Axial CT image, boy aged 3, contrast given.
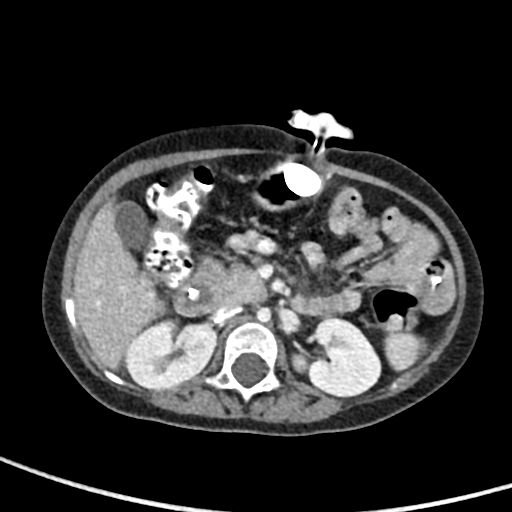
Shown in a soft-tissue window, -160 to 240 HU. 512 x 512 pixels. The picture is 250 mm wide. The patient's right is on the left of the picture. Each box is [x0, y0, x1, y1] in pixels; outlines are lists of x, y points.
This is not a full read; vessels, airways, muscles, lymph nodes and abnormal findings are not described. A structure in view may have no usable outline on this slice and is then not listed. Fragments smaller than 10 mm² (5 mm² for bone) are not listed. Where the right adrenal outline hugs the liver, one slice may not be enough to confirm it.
Outlined structures:
[{"structure": "liver", "location": ["outline 113,196 111,221 115,233 135,261 140,284 162,302 165,309 161,316 130,340 116,369 107,367 91,349 75,307 76,271 86,236 98,211"], "area": "19.4 cm²"},
{"structure": "gallbladder", "location": ["[113, 200, 149, 250]"], "area": "3.3 cm²"},
{"structure": "right kidney", "location": ["outline 165,320 171,320 179,327 208,324 215,334 213,351 204,366 184,381 161,388 144,387 138,384 128,371 126,354 137,336"], "area": "11.0 cm²"},
{"structure": "large intestine", "location": ["outline 193,163 212,166 216,184 189,229 187,242 195,261 193,272 172,293 170,304 174,314 167,315 165,303 147,290 139,274 140,263 151,241 152,225 157,219 144,195 153,182", "[327, 186, 379, 238]", "[372, 288, 419, 332]"], "area": "24.1 cm²"},
{"structure": "duodenum", "location": ["outline 206,256 213,257 221,264 226,272 229,286 263,285 267,290 267,297 261,301 221,306 195,316 185,316 179,313 173,306 172,298 192,277 198,264"], "area": "7.2 cm²"},
{"structure": "small intestine", "location": ["[224, 228, 278, 256]", "[289, 284, 361, 316]", "[300, 240, 326, 274]", "outline 373,234 377,234 383,242 383,248 380,251 355,261 340,271 336,271 332,267 332,259 356,248 360,244 360,240 362,238", "outline 389,205 429,225 439,235 440,253 450,262 456,285 455,302 448,312 441,315 425,313 420,298 414,291 364,280 363,276 369,268 400,250 399,244 382,232 380,216"], "area": "23.9 cm²"},
{"structure": "pancreas", "location": ["[228, 267, 261, 284]"], "area": "1.2 cm²"},
{"structure": "spinal canal", "location": ["[232, 354, 264, 386]"]},
{"structure": "stomach", "location": ["outline 283,162 295,162 311,168 322,179 324,184 323,191 314,200 283,211 276,212 263,209 254,201 254,188 264,171"], "area": "6.4 cm²"},
{"structure": "left kidney", "location": ["outline 328,319 343,319 354,325 370,343 379,359 381,370 378,379 358,395 342,397 327,393 316,387 308,375 299,373 292,364 291,357 294,354 301,354 310,364 326,358 325,347 315,339 314,334 317,326"], "area": "10.5 cm²"},
{"structure": "spleen", "location": ["[384, 332, 428, 371]"], "area": "3.2 cm²"},
{"structure": "bones", "location": ["[66, 299, 75, 324]", "[106, 372, 122, 383]", "outline 248,323 261,325 273,336 277,351 272,373 278,385 269,390 257,391 246,399 237,388 219,387 207,380 214,379 221,372 224,365 226,343 230,334 with a hole 244,352 257,353 266,361 270,368 267,375 250,388 243,387 234,378 230,369 234,360"]},
{"structure": "skin surface", "location": ["outline 226,124 273,127 306,140 315,145 316,150 336,148 344,152 367,151 387,156 416,172 445,199 464,226 477,254 483,281 483,308 479,331 469,355 442,386 403,411 371,425 347,431 281,436 203,431 131,417 100,403 75,379 52,345 42,312 46,261 62,218 92,177 125,150 167,132"]}]